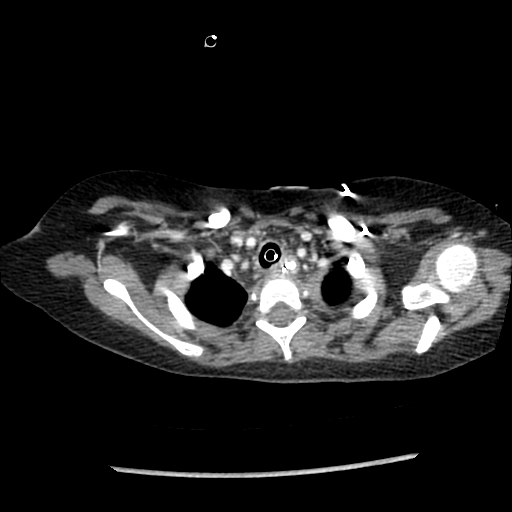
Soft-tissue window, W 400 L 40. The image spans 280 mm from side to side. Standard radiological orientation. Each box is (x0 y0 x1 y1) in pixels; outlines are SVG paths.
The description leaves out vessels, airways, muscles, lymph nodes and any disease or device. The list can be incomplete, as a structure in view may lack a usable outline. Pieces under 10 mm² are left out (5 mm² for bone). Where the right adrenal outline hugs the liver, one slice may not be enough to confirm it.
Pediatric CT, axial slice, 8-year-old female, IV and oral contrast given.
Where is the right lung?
At (186 266 246 325).
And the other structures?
- Spinal canal: (269 301 292 325)
- Esophagus: (278 256 299 277)
- Left lung: (322 269 349 302)
- Bones: outline M107 279H113L118 281L124 286L135 308L154 327L162 333L179 341L199 347L202 351L201 353L199 355H188L182 353L173 344L151 329L135 314L133 310L121 298L110 293L104 287V282Z; outline M170 293L175 294L188 312L190 316V321L193 326L191 328L181 326L177 322L176 318L169 308L168 296Z; (186 261 203 279); (206 209 229 228); outline M302 316L305 318V322L294 333L289 341L288 346L290 356L287 359L280 344L267 332L256 325V322L258 320L264 319L274 327L285 328L289 326L296 318Z; (259 279 301 312); (329 216 354 239); (346 253 365 277); outline M371 293H374L376 297L374 306L365 317H355L354 311L356 306Z; (402 283 448 309); outline M433 316L437 318L440 324V328L427 349L418 352L416 348L424 326L428 320Z; (436 245 476 291)
- Skin surface: outline M116 170L155 171L201 184L230 188L342 187L368 177L404 176L456 190L488 207L510 224V299L497 338L485 354L450 371L421 379L387 382L287 384L192 377L162 371L107 351L72 333L1 285L0 250L1 243L29 230L72 186L91 176Z